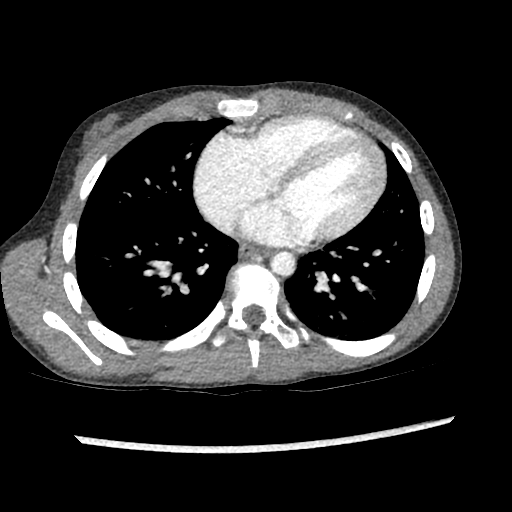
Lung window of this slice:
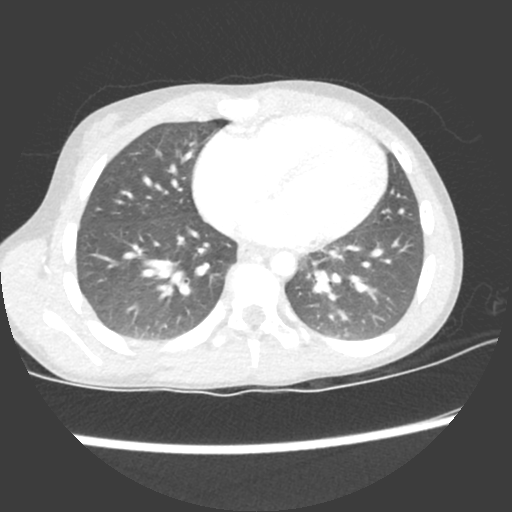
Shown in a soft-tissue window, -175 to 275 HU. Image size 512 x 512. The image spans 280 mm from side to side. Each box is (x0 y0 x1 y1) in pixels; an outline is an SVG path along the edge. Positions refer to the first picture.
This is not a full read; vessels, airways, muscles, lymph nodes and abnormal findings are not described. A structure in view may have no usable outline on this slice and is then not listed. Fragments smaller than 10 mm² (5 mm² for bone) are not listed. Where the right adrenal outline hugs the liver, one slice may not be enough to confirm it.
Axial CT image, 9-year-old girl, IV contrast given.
Structures:
Right breast: outline M140 96L154 97L158 102L146 113L106 135L78 163H75L70 152V141L77 127L89 116L103 108Z; area 6.9 cm²
Right lung: outline M215 118L228 122L201 148L191 172V196L201 218L237 245L235 261L225 273L221 294L196 325L172 337L119 333L102 322L78 282L76 240L90 194L106 165L153 126L165 122H207Z with a hole M133 243L143 250L142 255L126 260L123 255L132 250Z with a hole M146 259L174 261L175 267L187 278L190 293L184 296L176 289L170 296L160 298L157 286L167 280L145 278L141 271L145 268L143 261Z with a hole M205 261L210 267L204 275L197 276L195 269Z; area 67.7 cm²
Heart: outline M294 114L336 118L373 139L385 161L386 179L380 197L351 228L309 249L270 246L222 232L203 216L193 194L194 173L203 149L217 133L230 126Z; area 62.0 cm²
Esophagus: (238 242 260 258)
Vertebral canal: (242 305 265 324)
Left lung: outline M387 152L395 157L409 181L417 201L423 234V260L413 298L395 324L372 337L350 339L347 331L343 335L321 333L296 314L284 287L311 252L328 254L332 259L344 258L336 245L334 249L327 246L361 223L384 194L388 184Z with a hole M350 243L358 245L360 250L353 252L342 248Z with a hole M376 247L384 252L373 258L369 253Z with a hole M315 268L328 273L335 271L342 277L339 284L331 285L337 296L334 302L311 290Z with a hole M352 274L376 289L375 300L353 287L348 277Z with a hole M338 309L348 317L345 321L336 313Z; area 37.1 cm²
Bone: outline M46 311H52L57 314L88 349L102 362L99 365L95 364L65 332L49 326L43 320L42 317Z; (61 223 76 262); (63 272 82 313); outline M103 156H105V162L90 191L82 199L80 197V188L82 182L94 164Z; outline M90 320L98 322L120 336L125 342L127 348L132 353L123 354L104 345L90 331L87 325L88 321Z; outline M219 302L222 303L225 313L223 317L213 327L209 335L203 341L190 348L173 351L163 349L165 345L172 340L198 326L213 311Z; (213 337 223 346); (218 99 258 117); outline M248 264L263 267L277 280L279 290L275 310L281 321L297 334L298 343L295 346L285 348L272 333H267L260 329L266 315L265 310L256 303H251L242 309V319L246 324L244 329L231 327L228 324L233 311L232 302L236 297L233 282L235 272L239 267Z; (248 340 259 367); outline M388 334H392L394 336L392 341L384 348L367 356H351L344 354L334 349L325 339L330 338L342 341H364Z; (391 142 411 172); (418 255 435 301); (420 200 434 233)
Body surface (skin): outline M288 81L330 84L372 100L408 130L429 159L451 204L461 249L457 293L439 328L414 350L383 365L284 385H243L205 390L95 388L68 381L33 357L15 337L1 300L0 245L42 203L62 151L74 131L102 108L148 92L189 85L232 86Z